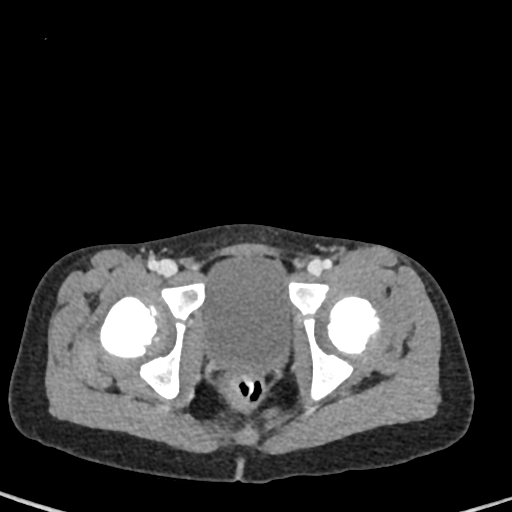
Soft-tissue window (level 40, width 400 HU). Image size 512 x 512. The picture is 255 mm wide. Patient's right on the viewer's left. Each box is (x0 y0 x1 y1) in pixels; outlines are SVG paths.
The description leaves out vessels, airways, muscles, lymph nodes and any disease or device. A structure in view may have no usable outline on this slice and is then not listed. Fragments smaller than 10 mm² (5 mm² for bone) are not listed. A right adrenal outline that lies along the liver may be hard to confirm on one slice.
CT, axial slice, male aged 5, with contrast.
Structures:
Right femoral head: outline M125 298H136L151 305L158 317L159 338L149 351L140 355H116L105 348L100 338L101 328L109 312Z. The urinary bladder is at outline M231 258L266 259L282 273L289 312V336L281 357L269 367H233L219 361L209 351L207 279L215 265Z. The rectum is at (218 370 265 413). Left femoral head at (328 297 379 352). The other bones are at outline M177 323L183 324L184 326L178 367L179 386L178 392L174 397L165 398L160 395L140 375V369L144 364L159 357H165L171 352L176 344Z; (161 283 204 319); (289 282 328 314); outline M306 319H312L314 321L313 335L316 345L325 354L334 355L352 367L350 374L345 379L327 394L318 399H314L311 394L313 362L308 335L304 325V321Z. Skin surface at outline M228 224H260L370 242L397 250L423 266L447 299L471 373L473 411L461 437L436 453L392 467L320 477H294L261 485H221L147 477L92 465L24 435L10 414L9 384L30 301L48 269L60 258L81 248L144 242Z.